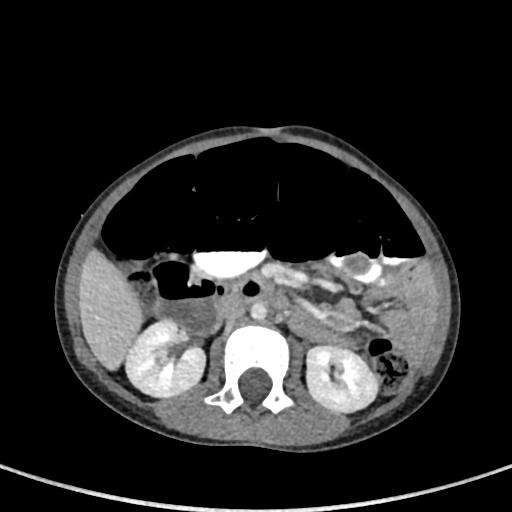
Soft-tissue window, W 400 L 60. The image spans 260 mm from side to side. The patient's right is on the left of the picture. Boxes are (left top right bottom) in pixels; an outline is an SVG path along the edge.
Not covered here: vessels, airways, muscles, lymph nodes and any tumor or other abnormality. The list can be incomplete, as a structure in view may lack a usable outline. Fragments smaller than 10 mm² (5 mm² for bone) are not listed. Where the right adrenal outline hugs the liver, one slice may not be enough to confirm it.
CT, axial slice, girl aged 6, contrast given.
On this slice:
Liver: outline M91 250L99 251L114 265L141 311L139 328L121 363L113 370L106 368L91 350L80 318V277Z. Large intestine at outline M256 135L306 143L338 158L346 168L340 183L351 185L359 196V217L352 218L318 196L306 201L279 200L252 218L226 217L215 211L213 224L189 254L163 257L144 266L155 291L154 311L146 319L140 301L118 266V259L102 243L100 229L106 215L127 188L156 163L193 153L196 167L201 151Z; (366 336 416 395). The right kidney is at outline M161 320L173 322L177 326L174 338L166 347L169 358L177 359L193 347L200 348L205 354V364L199 381L191 388L169 397H154L142 392L131 383L126 372V357L133 343L144 330Z. Duodenum: outline M167 259L184 260L205 276L223 284L256 278L286 296L289 307L279 309L264 300L247 304L231 298L224 305L221 325L215 332L204 336L190 333L175 321L161 317L156 308L157 291L151 269L156 263Z. The small intestine is at outline M349 165L374 176L393 192L425 244L437 293V316L429 344L419 362L396 346L390 330L378 318L387 310L407 308L400 297L370 302L363 295L369 288L367 284L346 283L330 270L304 263L283 264L268 259L238 277L221 280L206 274L193 259L195 251L219 218L252 220L276 203H305L318 199L359 221L362 218V198L357 188L346 181Z; outline M295 303L322 325L352 338L359 337V346L357 348H353L332 344L311 343L299 337L286 322V319L291 314L292 307Z. Spinal canal: (239 369 271 402). The left kidney is at outline M320 345L351 350L368 366L377 381V393L371 402L357 410L341 412L322 405L312 397L306 384V355L311 348Z. Skeleton at outline M245 326H260L272 330L278 333L287 345V368L281 385L291 403L277 412L264 405V400L272 388V379L263 368L257 366L249 367L240 374L237 386L242 400L231 411L226 412L220 406L206 401L208 397L218 393L225 384L224 357L229 337Z. The outer skin contour is at outline M286 126L316 128L356 148L406 190L439 230L453 260L460 300L458 336L445 375L431 396L398 424L361 443L321 453L294 454L259 447L189 443L130 421L85 387L68 363L60 343L54 291L60 259L73 229L92 202L114 181L186 138L227 127L267 130Z.